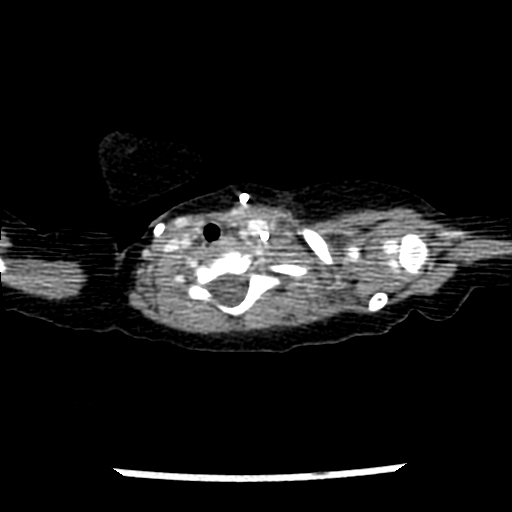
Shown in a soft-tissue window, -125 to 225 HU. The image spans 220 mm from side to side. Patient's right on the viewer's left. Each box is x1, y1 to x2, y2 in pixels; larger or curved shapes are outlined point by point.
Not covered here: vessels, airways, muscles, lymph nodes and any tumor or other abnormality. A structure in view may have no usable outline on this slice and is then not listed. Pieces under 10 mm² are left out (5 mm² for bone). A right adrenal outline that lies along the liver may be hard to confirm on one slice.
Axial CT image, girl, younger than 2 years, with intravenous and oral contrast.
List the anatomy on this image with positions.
Vertebral canal: x1=211 y1=276 x2=248 y2=303. The esophagus is at x1=223 y1=234 x2=237 y2=246. Bone at x1=191 y1=287 x2=208 y2=297; outline [230, 252, 237, 252, 241, 257, 244, 255, 249, 256, 248, 259, 250, 262, 244, 271, 241, 273, 233, 273, 227, 271, 217, 275, 205, 283, 200, 283, 198, 281, 197, 270, 199, 268, 209, 268, 216, 260, 222, 258, 224, 254]; outline [252, 275, 261, 275, 274, 278, 278, 282, 262, 292, 259, 297, 244, 311, 236, 314, 224, 311, 220, 306, 233, 308, 239, 305, 245, 299, 249, 289, 249, 283]; x1=271 y1=264 x2=305 y2=276; x1=302 y1=230 x2=331 y2=263; x1=349 y1=248 x2=357 y2=258; x1=370 y1=294 x2=386 y2=309; outline [409, 234, 417, 236, 425, 245, 426, 249, 425, 259, 414, 273, 408, 271, 400, 263, 399, 251, 388, 253, 384, 247, 388, 241, 392, 240, 399, 247, 402, 244, 402, 239]. Body surface (skin): outline [346, 180, 377, 182, 400, 188, 448, 216, 485, 216, 505, 221, 511, 242, 510, 283, 503, 287, 490, 284, 474, 289, 440, 321, 432, 321, 410, 310, 379, 331, 306, 341, 282, 350, 184, 347, 170, 341, 133, 337, 116, 329, 73, 329, 9, 309, 3, 299, 0, 237, 7, 214, 41, 234, 72, 227, 94, 228, 112, 236, 117, 246, 123, 249, 136, 242, 153, 220, 174, 206, 229, 184, 249, 182, 279, 190, 296, 190]; outline [114, 130, 186, 144, 202, 156, 205, 166, 198, 176, 146, 201, 127, 207, 115, 205, 108, 197, 96, 158, 98, 143].